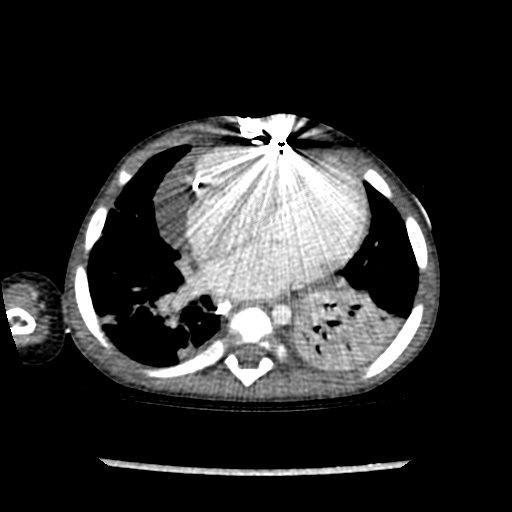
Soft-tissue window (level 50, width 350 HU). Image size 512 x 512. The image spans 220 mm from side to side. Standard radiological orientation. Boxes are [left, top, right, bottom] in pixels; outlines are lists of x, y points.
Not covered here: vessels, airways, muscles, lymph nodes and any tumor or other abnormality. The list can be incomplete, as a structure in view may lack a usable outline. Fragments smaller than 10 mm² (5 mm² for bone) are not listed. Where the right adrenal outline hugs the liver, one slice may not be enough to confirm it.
CT, axial slice, 2 y, boy, with intravenous and oral contrast.
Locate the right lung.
Outline 178,146 185,146 187,150 163,174 153,191 151,203 157,235 178,255 171,263 181,281 176,285 173,283 169,290 152,299 148,297 132,303 126,315 121,315 120,309 100,313 90,292 88,266 95,245 109,228 106,220 112,211 120,212 117,200 144,164; outline 141,308 145,309 153,318 158,319 165,328 170,330 181,329 186,334 186,339 175,350 174,362 159,365 135,359 123,351 108,334 107,327 116,327 121,320 129,320; [191, 311, 218, 342].
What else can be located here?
Heart: outline 213,146 262,147 285,153 310,154 349,168 357,176 365,199 363,234 356,249 327,275 278,295 245,300 213,294 194,265 184,229 194,164 203,152
Esophagus: [215, 298, 232, 314]
Spinal canal: [237, 345, 262, 367]
Left lung: outline 369,187 385,198 399,215 415,259 417,287 405,316 380,306 367,288 354,286 343,273 370,233 372,210 367,191
Bones: outline 17,307 27,312 35,322 33,330 29,333 16,334 13,332 13,327 10,326 7,311 9,309; outline 80,267 85,273 89,297 95,315 98,330 106,345 103,344 89,329 79,310 78,303 76,300 75,279 77,270; [86, 208, 105, 248]; outline 218,341 222,345 222,352 220,356 212,363 191,372 174,376 150,375 150,372 173,368 192,360 197,356 203,354; outline 230,355 235,357 237,361 237,366 240,369 257,369 259,367 260,362 264,358 270,360 272,365 268,370 257,377 248,385 246,385 225,362; outline 248,308 258,308 262,311 266,315 271,326 271,330 268,333 262,335 256,341 244,341 242,335 237,330 231,327 231,323 234,316; [364, 170, 390, 195]; outline 420,305 422,308 421,318 414,334 407,345 389,365 378,373 367,376 367,373 372,364 389,347 402,329 413,310; outline 409,218 412,218 415,221 423,236 427,257 426,264 424,267 421,267 418,264 410,241 407,229 407,221
Skin surface: outline 276,114 312,120 356,140 370,150 419,201 433,236 439,272 439,299 429,337 415,357 378,391 358,400 196,400 149,393 121,385 100,372 79,353 69,336 58,355 49,362 40,365 24,362 1,308 4,304 1,280 17,272 37,272 60,286 88,211 114,169 131,150 151,136 190,120 210,116 268,117